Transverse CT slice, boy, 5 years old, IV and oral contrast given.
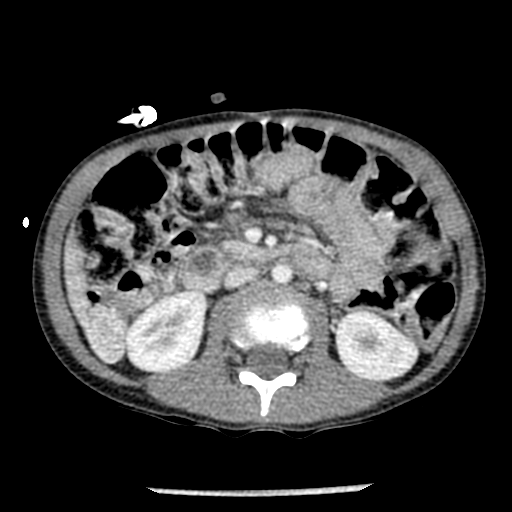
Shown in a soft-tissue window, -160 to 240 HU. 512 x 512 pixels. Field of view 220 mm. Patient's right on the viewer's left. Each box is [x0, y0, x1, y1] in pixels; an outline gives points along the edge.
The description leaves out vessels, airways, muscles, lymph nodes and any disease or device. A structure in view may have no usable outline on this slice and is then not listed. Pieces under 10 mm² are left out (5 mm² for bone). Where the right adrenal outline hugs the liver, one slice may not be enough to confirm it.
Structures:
- Vertebral canal: [247, 348, 289, 379]
- Liver: outline 71,233 74,234 75,238 75,244 81,271 83,296 87,309 88,317 87,324 85,327 82,326 74,309 66,280 65,254 68,238
- Duodenum: outline 287,243 302,244 328,256 333,261 329,275 319,281 308,280 297,276 288,266 275,263 269,271 257,265 227,269 219,285 211,291 202,287 189,287 182,279 182,268 187,257 194,249 201,246 212,245 222,254 249,254
- Small bowel: outline 290,148 308,152 314,159 313,173 316,176 341,186 357,200 382,247 380,278 351,287 338,302 333,300 330,287 338,255 327,230 293,208 286,188 274,191 250,172 256,161 285,154
- Large bowel: outline 245,120 303,124 345,136 379,150 415,177 451,236 459,273 457,308 445,338 434,351 423,351 409,333 375,311 366,307 342,310 341,303 352,291 374,286 384,277 387,264 384,242 361,200 340,182 318,173 319,160 312,151 301,145 289,144 280,153 259,155 249,165 247,173 266,188 263,193 223,199 207,212 189,216 198,227 200,241 183,257 179,268 179,287 157,297 128,323 123,336 123,354 117,361 107,363 98,356 86,332 90,309 76,227 86,198 108,169 133,152
- Right kidney: outline 190,291 200,292 205,304 201,329 192,356 184,363 165,370 146,370 136,366 126,348 126,336 131,326 156,302 173,294
- Left kidney: outline 353,312 370,313 406,335 417,349 412,364 401,374 390,379 370,379 351,372 341,358 336,332 341,319
- Bone: outline 242,371 249,371 266,381 271,381 284,373 290,372 295,375 295,382 293,385 290,386 283,385 279,387 272,394 266,414 262,415 260,413 262,409 260,394 252,385 243,384 240,381 239,374; [245, 304, 308, 350]
- Body surface (skin): outline 209,109 230,109 251,116 288,110 344,115 401,133 419,143 440,162 471,212 485,266 484,300 477,328 463,356 443,381 425,394 366,422 310,432 248,432 213,429 127,409 85,385 65,367 41,328 32,287 36,238 54,194 84,158 124,129 168,122